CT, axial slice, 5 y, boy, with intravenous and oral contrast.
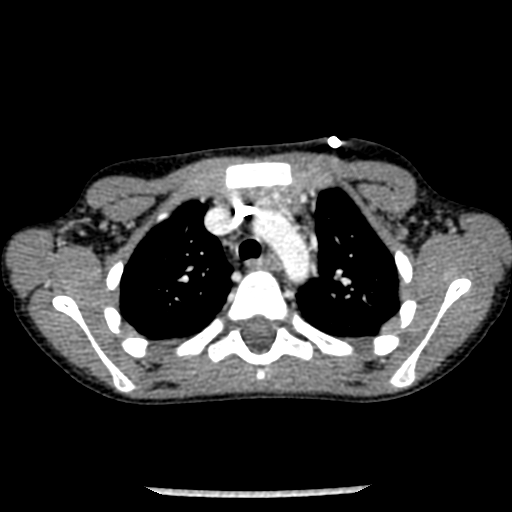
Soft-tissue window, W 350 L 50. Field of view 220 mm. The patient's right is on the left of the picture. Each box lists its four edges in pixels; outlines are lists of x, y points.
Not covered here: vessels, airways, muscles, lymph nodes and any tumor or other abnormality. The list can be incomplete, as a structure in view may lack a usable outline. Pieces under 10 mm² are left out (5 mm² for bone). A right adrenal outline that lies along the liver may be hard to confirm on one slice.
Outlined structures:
The spinal canal is at left=245, top=317, right=273, bottom=349. Right lung at outline (187, 198) (195, 198) (207, 206) (206, 227) (229, 250) (237, 265) (231, 274) (231, 291) (221, 311) (199, 332) (181, 339) (148, 339) (134, 330) (120, 313) (120, 280) (132, 250) (144, 233) (164, 218) (175, 204). Left lung: outline (331, 189) (340, 190) (352, 202) (393, 260) (397, 277) (397, 308) (373, 333) (331, 333) (311, 323) (299, 306) (301, 290) (320, 275) (315, 212) (320, 195) with a hole (338, 270) (350, 280) (349, 284) (344, 285) (336, 278). Esophagus: left=265, top=250, right=283, bottom=271. Bones: outline (60, 295) (67, 296) (75, 302) (93, 340) (105, 356) (113, 364) (117, 366) (122, 366) (125, 369) (127, 378) (133, 385) (133, 388) (127, 391) (123, 391) (115, 385) (108, 367) (102, 361) (92, 345) (92, 342) (86, 332) (72, 317) (54, 307) (52, 300) (56, 296); left=104, top=307, right=120, bottom=333; left=106, top=262, right=122, bottom=289; left=122, top=337, right=147, bottom=357; outline (215, 320) (219, 320) (221, 322) (221, 329) (198, 353) (186, 355) (178, 354) (178, 348) (182, 344) (202, 332) (210, 326); outline (280, 328) (283, 328) (298, 340) (309, 343) (312, 347) (311, 356) (308, 359) (305, 359) (288, 353) (283, 353) (278, 358) (266, 364) (248, 362) (234, 352) (229, 353) (217, 361) (214, 361) (209, 356) (208, 349) (210, 346) (223, 340) (234, 330) (239, 333) (242, 341) (250, 352) (257, 355) (264, 354) (270, 350); left=226, top=162, right=291, bottom=188; left=229, top=271, right=286, bottom=319; left=256, top=371, right=263, bottom=379; outline (295, 315) (303, 322) (318, 331) (346, 343) (351, 348) (350, 353) (343, 355) (335, 355) (322, 351) (313, 341) (295, 328) (293, 323) (293, 318); left=374, top=335, right=398, bottom=355; outline (460, 278) (465, 278) (469, 280) (470, 286) (467, 291) (451, 303) (438, 320) (436, 326) (415, 361) (413, 380) (407, 385) (394, 385) (391, 382) (394, 374) (426, 337) (444, 302) (450, 284) (454, 280); left=395, top=251, right=412, bottom=282; left=400, top=300, right=416, bottom=327. The skin surface is at outline (326, 136) (360, 138) (386, 146) (407, 159) (441, 193) (482, 209) (510, 226) (510, 300) (476, 347) (440, 379) (409, 395) (369, 403) (312, 399) (244, 399) (169, 405) (127, 403) (101, 395) (76, 381) (37, 346) (22, 326) (1, 287) (1, 243) (21, 228) (61, 213) (103, 168) (133, 158).